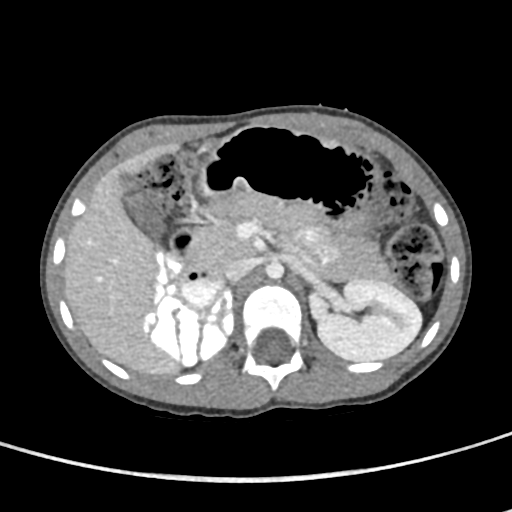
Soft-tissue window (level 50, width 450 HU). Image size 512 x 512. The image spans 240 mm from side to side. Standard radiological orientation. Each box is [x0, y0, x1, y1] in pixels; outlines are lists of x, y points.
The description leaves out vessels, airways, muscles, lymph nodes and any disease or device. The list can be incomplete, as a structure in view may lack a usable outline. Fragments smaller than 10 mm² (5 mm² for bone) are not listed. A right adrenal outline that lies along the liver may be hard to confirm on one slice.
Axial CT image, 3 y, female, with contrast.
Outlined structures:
| Label | Position |
|---|---|
| Liver | outline 169,143 176,144 177,149 152,159 137,172 120,170 116,175 123,210 151,243 155,260 153,290 141,321 141,331 152,346 169,356 180,368 173,375 157,376 113,361 88,341 70,308 64,276 70,232 88,209 101,177 128,158; area 29.9 cm² |
| Gallbladder | outline 121,172 124,172 133,178 146,199 165,221 166,230 164,237 160,242 158,243 154,241 142,229 126,206 119,184 119,174; area 3.4 cm² |
| Large bowel | outline 180,149 188,150 196,155 198,170 192,180 192,191 188,200 183,205 177,205 170,214 164,216 145,194 135,175 153,161 168,154 173,154; outline 381,164 397,172 411,185 414,192 413,213 418,220 433,228 443,252 445,262 441,285 425,301 412,298 392,283 391,266 382,254 378,240 371,234 372,221 383,189; area 18.8 cm² |
| Small bowel | outline 156,244 177,259 180,266 176,280 177,296 190,310 210,310 228,284 231,288 234,327 227,343 212,357 190,367 182,366 151,343 144,332 143,320 150,307 157,279; outline 231,194 248,194 288,204 306,205 340,225 367,227 380,251 345,253 325,265 308,264 284,250 260,219 232,225 223,217 208,212 200,215 197,212 202,202; area 26.0 cm² |
| Duodenum | outline 186,226 191,230 194,237 194,258 196,260 208,260 215,264 223,273 225,279 222,291 212,304 204,310 197,310 186,305 182,301 178,290 182,264 170,247 169,242 177,230; area 5.7 cm² |
| Pancreas | [193, 226, 254, 266]; [312, 254, 391, 282]; area 7.3 cm² |
| Stomach | outline 247,125 292,128 350,144 369,154 379,165 381,188 368,222 362,226 340,223 312,205 252,193 231,192 217,197 205,194 198,185 204,158 221,140; area 27.1 cm² |
| Left kidney | outline 356,279 376,280 393,286 420,312 421,323 415,337 391,357 377,361 351,361 328,349 318,335 317,321 311,314 308,301 310,292 330,302 329,313 348,316 359,322 365,315 376,314 372,305 351,303 345,297 344,286; area 13.7 cm² |
| Bone | [53, 238, 65, 263]; [60, 301, 72, 328]; [72, 199, 85, 215]; [102, 360, 128, 378]; [176, 373, 200, 384]; [243, 286, 301, 345]; outline 297,351 302,361 300,367 295,371 286,374 279,381 275,389 272,388 270,383 264,377 260,375 250,374 246,370 244,370 248,353 257,365 266,365 272,368 276,368 282,364 289,363 293,355; [348, 362, 381, 372]; [422, 322, 438, 346]; [434, 204, 447, 225]; [450, 257, 459, 282] |
| Body surface (skin) | outline 286,105 340,108 378,123 414,150 445,186 465,223 471,251 467,303 450,341 423,372 400,390 385,399 363,405 281,409 232,419 175,415 138,404 109,390 86,373 64,348 52,328 42,300 42,245 50,218 64,190 100,146 141,120 177,114 231,114 |